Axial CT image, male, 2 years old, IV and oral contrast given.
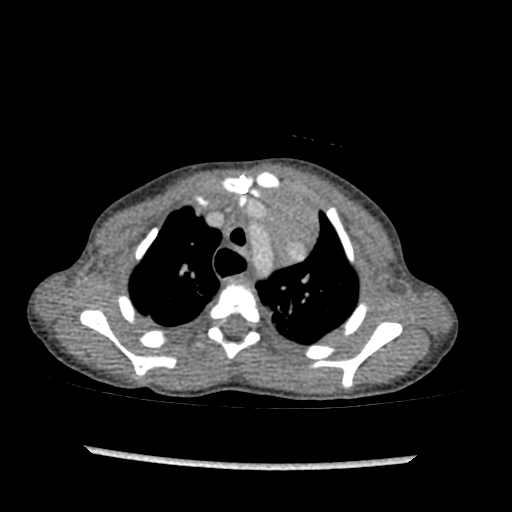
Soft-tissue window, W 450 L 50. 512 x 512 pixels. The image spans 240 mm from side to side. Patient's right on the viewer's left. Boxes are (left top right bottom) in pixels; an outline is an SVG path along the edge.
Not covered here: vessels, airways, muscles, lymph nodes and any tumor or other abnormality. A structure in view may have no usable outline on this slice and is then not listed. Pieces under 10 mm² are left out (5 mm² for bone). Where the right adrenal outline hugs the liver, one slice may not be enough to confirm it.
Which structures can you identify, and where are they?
- Right lung: outline M186 207L221 235L210 259L218 285L213 293L207 295L195 291L206 301L194 317L176 325H163L134 304L130 280L168 217Z with a hole M184 261L195 271V280L187 274L181 278L177 276Z
- Esophagus: outline M223 244H229L234 246L244 251L249 256L251 266L247 274L226 281L222 280L218 276L214 269L213 258L216 251Z
- Spinal canal: outline M231 314L240 315L243 317L247 324V331L240 338L228 337L222 330V326L225 319Z
- Left lung: outline M321 216L333 229L343 257L355 276L357 297L349 314L340 323L315 340L304 343L288 333V325L281 328L275 317L282 316L287 320L294 313V301L290 298L284 308L279 303L274 306L268 301L266 303L260 296L257 284L265 283L279 270L297 264L308 265L306 261L322 231Z with a hole M308 270L312 272V279L309 284L301 286L299 279Z
- Skeleton: outline M87 310L100 311L104 316L109 329L119 344L135 356L172 358L175 360L174 366H153L147 369L143 374H137L132 361L110 338L87 326L81 321V314Z; (119 297 133 322); (135 228 157 258); (142 331 162 347); outline M214 327H216L220 331L222 334L221 340L226 344L232 343L240 345L244 342L245 337L250 332H255L258 334L259 338L253 343L239 350L232 357H229L223 345L219 341L209 336L208 332L211 328Z; outline M232 284L236 286H241L250 292L255 301V308L258 313L257 321H249L238 311L232 312L223 318H213L211 316L210 313L219 302L221 293Z; (257 172 278 187); outline M384 322H393L399 324L402 329L400 333L367 356L357 366L353 374L352 383L349 386H345L342 383L344 370L341 367L328 365L314 366L318 360L308 357L307 355L311 347L320 345L331 349V351L321 359L324 361H345L353 359L365 347L378 326Z; outline M330 208H333L335 210L339 222L349 240L353 250L352 259L348 256L335 226L326 213Z; (346 305 365 334)
- Outer skin contour: outline M263 158H294L321 166L354 185L383 211L397 234L410 269L447 299L456 317L453 343L433 369L401 390L360 399L293 401L233 392L172 397L95 381L62 363L46 348L29 321L30 298L41 282L79 255L95 222L112 203L147 182L184 166Z